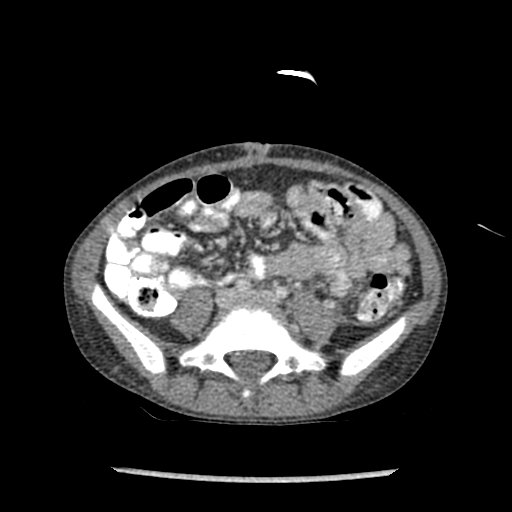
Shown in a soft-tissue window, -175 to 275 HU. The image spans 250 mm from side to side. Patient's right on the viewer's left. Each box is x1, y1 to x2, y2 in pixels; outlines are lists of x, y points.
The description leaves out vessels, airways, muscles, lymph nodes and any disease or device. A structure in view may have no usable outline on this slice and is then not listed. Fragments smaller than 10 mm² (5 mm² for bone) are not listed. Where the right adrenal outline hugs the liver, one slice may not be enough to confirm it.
Transverse CT slice, boy, 6 years old, IV and oral contrast given.
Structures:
- Small intestine: outline [324, 180, 356, 184, 377, 198, 383, 209, 393, 216, 395, 238, 409, 251, 410, 271, 370, 272, 343, 292, 333, 289, 325, 277, 301, 279, 283, 275, 264, 280, 239, 277, 226, 285, 196, 285, 173, 291, 160, 278, 142, 274, 133, 267, 144, 236, 151, 230, 183, 233, 188, 241, 179, 252, 178, 259, 207, 276, 224, 276, 237, 270, 250, 253, 272, 255, 297, 242, 316, 243, 317, 237, 281, 202, 275, 206, 275, 219, 269, 229, 261, 229, 249, 219, 232, 219, 220, 232, 212, 234, 197, 232, 190, 223, 199, 213, 225, 203, 238, 190, 262, 191, 276, 196, 308, 182]
- Large intestine: outline [205, 173, 222, 173, 231, 178, 232, 189, 223, 201, 190, 214, 158, 216, 146, 225, 139, 237, 130, 263, 131, 271, 156, 280, 177, 301, 175, 309, 167, 315, 139, 315, 116, 298, 104, 282, 108, 240, 123, 216, 149, 191, 174, 178]; x1=355 y1=273 x2=406 y2=324
- Skeleton: outline [96, 286, 99, 287, 111, 306, 159, 349, 164, 365, 161, 371, 153, 373, 146, 369, 128, 339, 118, 327, 93, 303, 92, 294]; outline [239, 309, 250, 312, 260, 310, 269, 314, 286, 330, 292, 341, 302, 349, 316, 353, 324, 365, 320, 364, 320, 369, 317, 370, 304, 368, 298, 372, 293, 370, 285, 374, 278, 373, 263, 381, 262, 378, 278, 361, 277, 356, 267, 350, 239, 349, 226, 352, 222, 359, 232, 376, 180, 362, 180, 357, 185, 352, 198, 346, 232, 311]; x1=243 y1=390 x2=249 y2=396; outline [401, 318, 404, 319, 404, 326, 398, 337, 369, 365, 355, 374, 348, 375, 342, 373, 341, 371, 344, 362, 352, 352, 376, 338]
- Outer skin contour: outline [234, 142, 297, 144, 340, 156, 390, 186, 419, 215, 433, 235, 447, 276, 443, 316, 423, 363, 396, 391, 354, 411, 313, 423, 210, 423, 175, 413, 127, 391, 97, 371, 80, 351, 70, 328, 64, 301, 64, 268, 80, 233, 121, 192, 159, 168, 199, 150]